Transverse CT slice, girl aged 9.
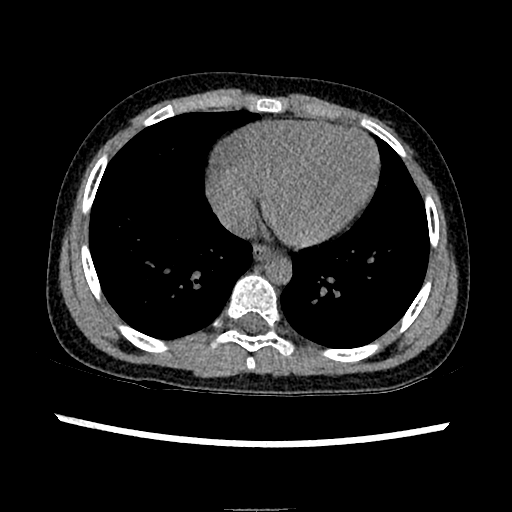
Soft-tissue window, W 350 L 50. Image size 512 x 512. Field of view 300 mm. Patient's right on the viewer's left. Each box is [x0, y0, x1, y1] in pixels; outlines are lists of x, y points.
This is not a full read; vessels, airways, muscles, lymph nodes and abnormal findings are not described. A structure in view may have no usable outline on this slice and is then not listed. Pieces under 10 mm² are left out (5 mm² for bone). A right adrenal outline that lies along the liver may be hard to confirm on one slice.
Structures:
| Structure | Location |
|---|---|
| Right lung | outline 240,110 256,117 230,127 211,144 203,164 203,194 218,222 251,247 251,262 235,280 219,312 200,329 170,339 143,333 125,321 106,298 90,252 90,216 102,177 110,161 149,126 192,112 with a hole 195,269 202,271 199,290 194,290 189,281 |
| Heart | outline 282,115 321,118 356,127 371,137 379,155 378,179 359,216 329,239 306,247 253,240 232,232 215,213 205,191 208,158 224,135 247,122 |
| Spinal canal | [241, 312, 264, 333] |
| Esophagus | [254, 244, 276, 260] |
| Left lung | outline 378,140 382,140 401,159 421,197 429,239 427,266 419,290 405,312 389,328 368,343 356,347 329,347 305,337 290,324 280,297 294,273 293,258 335,242 366,211 378,189 382,170 with a hole 375,249 378,251 376,260 367,264 365,259 with a hole 321,275 332,275 336,285 324,280 317,284 315,281 with a hole 320,285 325,285 328,293 313,306 310,302 318,295 with a hole 332,287 342,292 337,299 331,293 |
| Bones | outline 84,246 86,247 89,253 97,276 99,284 98,298 90,289 83,270 81,252; outline 103,157 105,157 106,161 105,167 99,180 91,204 87,210 84,211 82,205 87,180 94,166; outline 121,326 131,328 146,336 160,341 165,347 165,349 159,352 154,352 138,347 122,333 120,329; [145, 105, 173, 125]; outline 230,330 234,330 241,335 252,337 259,335 264,336 269,332 273,332 279,338 287,342 291,346 292,350 285,355 281,353 276,347 270,344 262,346 254,351 250,351 235,341 229,340 223,342 218,340 218,338 222,334; [228, 276, 276, 325]; [247, 358, 254, 367]; [258, 99, 281, 111]; outline 368,345 376,345 377,347 369,355 356,361 344,362 332,359 324,354 326,351 332,349 345,350 360,348; outline 363,120 376,124 395,138 402,147 404,155 398,153 385,140 363,125; outline 427,283 429,283 430,289 423,307 414,320 403,331 401,331 400,330 402,326 402,321 406,312 417,295; [426, 197, 439, 245] |
| Skin surface | outline 198,72 295,76 353,86 392,102 427,132 455,184 469,250 469,294 463,325 453,348 432,373 411,385 380,393 238,395 121,380 81,364 65,351 48,314 46,274 54,211 68,167 90,131 119,102 161,80 |